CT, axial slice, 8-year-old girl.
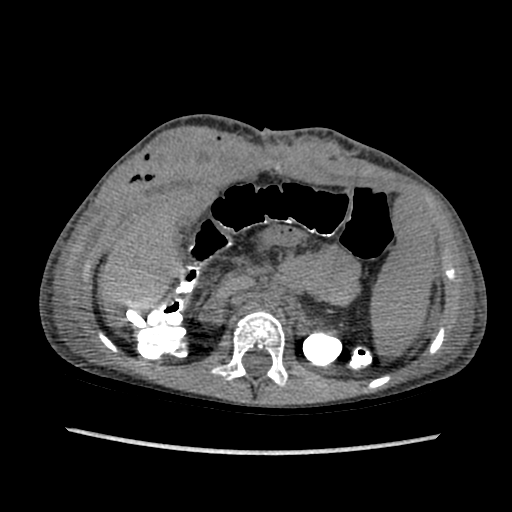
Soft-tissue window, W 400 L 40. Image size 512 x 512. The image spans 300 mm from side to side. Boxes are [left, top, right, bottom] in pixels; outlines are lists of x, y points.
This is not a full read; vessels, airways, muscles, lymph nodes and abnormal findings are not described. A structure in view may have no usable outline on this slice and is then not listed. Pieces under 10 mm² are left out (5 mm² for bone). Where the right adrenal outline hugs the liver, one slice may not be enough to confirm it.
Structures:
[{"structure": "liver", "location": ["outline 206,187 216,189 212,198 196,213 188,218 182,217 174,225 179,265 169,286 149,308 137,310 128,307 122,324 109,326 100,308 99,281 102,266 120,236 138,216 159,201 179,192"]},
{"structure": "large intestine", "location": ["outline 280,180 323,189 347,190 351,197 357,185 382,189 388,197 394,232 390,246 375,260 358,259 338,243 343,223 329,237 311,233 292,223 276,221 240,231 233,236 230,245 205,267 187,302 184,321 191,346 189,354 184,358 153,360 142,357 136,348 136,333 146,326 148,315 174,284 192,233 214,200 235,183 266,184", "[302, 333, 343, 365]", "[349, 345, 373, 369]"]},
{"structure": "duodenum", "location": ["[198, 298, 225, 326]"]},
{"structure": "pancreas", "location": ["outline 235,276 249,276 252,279 252,282 237,290 225,299 219,296 217,292 222,284 228,279"]},
{"structure": "spinal canal", "location": ["[242, 350, 271, 374]"]},
{"structure": "small intestine", "location": ["[256, 224, 307, 252]", "outline 332,242 361,264 358,277 361,288 350,305 340,307 326,303 275,277 274,272 284,259 313,252"]},
{"structure": "spleen", "location": ["outline 402,192 414,195 427,212 435,234 436,259 425,324 407,352 397,361 386,363 376,345 371,297 396,241 392,212 394,202"]},
{"structure": "skeleton", "location": ["[102, 336, 113, 349]", "outline 257,312 268,314 274,318 279,323 283,334 281,362 286,377 280,383 276,382 268,374 273,363 272,355 261,345 257,344 249,347 241,357 241,364 244,369 242,375 226,379 221,373 216,371 219,366 228,364 232,359 234,335 239,322", "[371, 377, 387, 387]", "[431, 332, 443, 351]"]},
{"structure": "outer skin contour", "location": ["outline 190,114 224,116 260,130 327,128 392,156 426,180 457,213 475,251 485,284 485,329 469,362 446,379 381,399 314,409 254,409 178,397 105,379 63,359 46,337 38,307 44,268 60,233 119,158 161,124"]}]